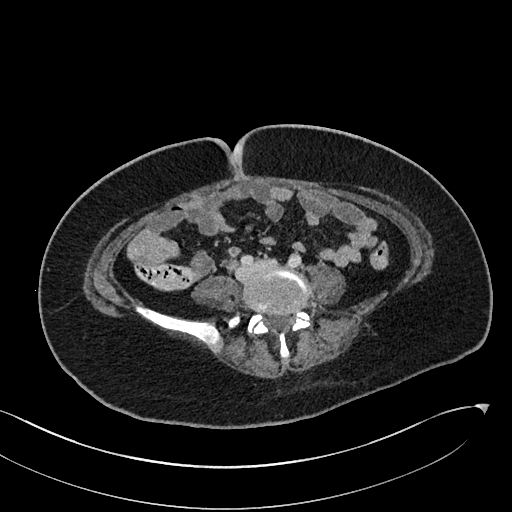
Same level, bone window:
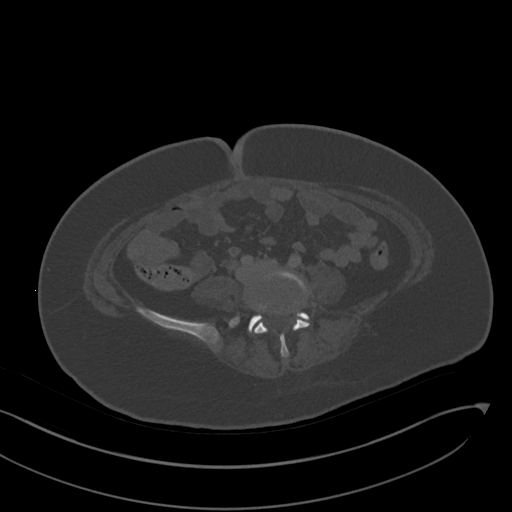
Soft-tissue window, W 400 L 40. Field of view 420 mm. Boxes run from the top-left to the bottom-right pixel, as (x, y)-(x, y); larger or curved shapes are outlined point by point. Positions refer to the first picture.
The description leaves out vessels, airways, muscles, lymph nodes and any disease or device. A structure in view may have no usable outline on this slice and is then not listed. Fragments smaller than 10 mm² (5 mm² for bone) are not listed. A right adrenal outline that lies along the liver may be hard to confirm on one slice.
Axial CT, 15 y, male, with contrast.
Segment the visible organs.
Small intestine: outline (246, 179) (262, 180) (294, 191) (288, 201) (279, 202) (284, 211) (276, 223) (266, 214) (265, 205) (254, 198) (231, 200) (222, 204) (218, 210) (236, 231) (218, 230) (212, 236) (206, 236) (200, 233) (197, 223) (188, 223) (184, 219) (161, 233) (179, 243) (180, 257) (154, 266) (133, 263) (126, 257) (128, 242) (167, 206) (223, 190); (189, 248)-(214, 275); (228, 245)-(241, 257); (244, 223)-(253, 232); (259, 235)-(276, 245); (292, 241)-(305, 252); outline (304, 188) (328, 192) (342, 201) (354, 204) (367, 216) (377, 220) (378, 227) (371, 233) (377, 236) (379, 241) (372, 248) (363, 247) (361, 249) (361, 262) (351, 261) (340, 267) (331, 261) (315, 256) (317, 251) (324, 246) (334, 251) (341, 244) (348, 244) (350, 242) (347, 232) (352, 227) (339, 220) (331, 210) (320, 218) (318, 224) (310, 225) (306, 219) (305, 211) (296, 197) (297, 191); 63.3 cm²
Large intestine: (134, 263)-(201, 291); (369, 240)-(388, 270); 11.9 cm²
Bones: outline (138, 308) (150, 310) (177, 320) (204, 323) (208, 326) (212, 326) (217, 332) (217, 338) (214, 342) (212, 342) (210, 340) (211, 337) (209, 335) (206, 335) (204, 337) (204, 340) (186, 331) (164, 327) (138, 311); (230, 318)-(238, 326); (248, 314)-(267, 333); outline (282, 271) (289, 272) (296, 276) (303, 283) (304, 287) (302, 287) (295, 279) (285, 277) (277, 273); (280, 334)-(287, 356); (293, 312)-(309, 330)
Skin surface: outline (272, 124) (321, 126) (366, 138) (415, 162) (449, 192) (469, 219) (489, 271) (493, 303) (484, 341) (461, 359) (319, 415) (290, 423) (211, 429) (145, 421) (104, 405) (60, 366) (42, 328) (38, 283) (44, 253) (56, 226) (86, 189) (138, 156) (195, 138) (216, 138) (232, 144) (247, 132)